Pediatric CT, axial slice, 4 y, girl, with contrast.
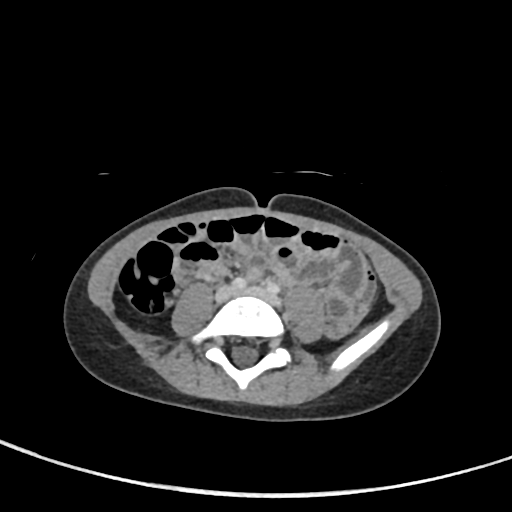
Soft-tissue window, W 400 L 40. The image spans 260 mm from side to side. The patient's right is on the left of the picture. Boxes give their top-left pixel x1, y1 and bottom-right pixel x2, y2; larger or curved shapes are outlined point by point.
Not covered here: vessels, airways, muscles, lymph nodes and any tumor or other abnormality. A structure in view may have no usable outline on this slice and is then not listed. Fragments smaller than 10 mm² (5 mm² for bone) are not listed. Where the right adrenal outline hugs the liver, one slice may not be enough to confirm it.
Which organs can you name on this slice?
Large intestine and small intestine.
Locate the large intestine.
Outline [148, 240, 159, 240, 171, 247, 174, 255, 172, 275, 176, 284, 171, 291, 174, 298, 173, 305, 166, 311, 152, 316, 142, 314, 134, 309, 118, 285, 118, 274, 123, 265]; outline [366, 313, 365, 316, 352, 329, 341, 337, 337, 339, 331, 339, 326, 335, 325, 325, 331, 327, 346, 326, 352, 324].
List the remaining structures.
Small intestine: outline [252, 213, 266, 213, 304, 228, 336, 234, 354, 244, 366, 256, 376, 275, 375, 296, 370, 307, 350, 323, 328, 324, 324, 299, 317, 289, 306, 285, 285, 288, 276, 274, 249, 282, 245, 278, 240, 255, 224, 244, 217, 247, 226, 276, 217, 282, 196, 281, 176, 296, 173, 292, 177, 285, 173, 272, 174, 248, 155, 236, 181, 222]
Bones: outline [238, 297, 255, 297, 269, 305, 278, 316, 283, 328, 282, 331, 273, 336, 220, 334, 202, 337, 199, 340, 194, 339, 196, 335, 209, 325, 227, 303]; outline [212, 348, 219, 349, 227, 360, 238, 370, 244, 370, 253, 367, 268, 354, 274, 353, 278, 348, 284, 349, 289, 354, 289, 360, 287, 360, 283, 365, 269, 367, 263, 370, 252, 378, 244, 388, 241, 388, 221, 364, 206, 356, 206, 352]; outline [384, 322, 387, 323, 386, 329, 371, 346, 344, 367, 340, 369, 332, 367, 333, 363, 342, 352]
Skin surface: outline [221, 187, 244, 190, 259, 200, 299, 194, 328, 202, 392, 240, 420, 264, 435, 291, 440, 328, 429, 363, 406, 391, 377, 409, 352, 417, 269, 422, 204, 413, 143, 399, 107, 385, 83, 367, 66, 337, 64, 304, 70, 284, 85, 259, 105, 239, 134, 220, 185, 196]